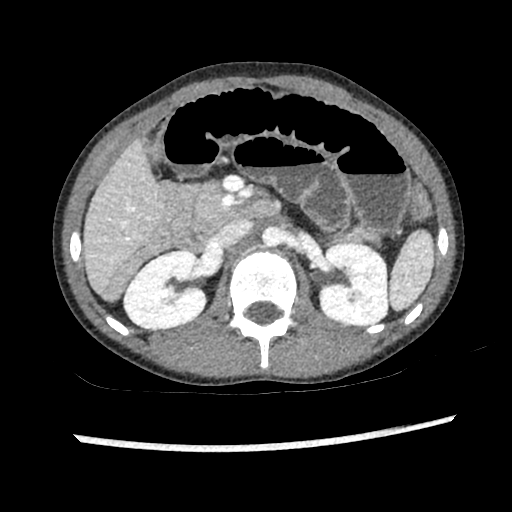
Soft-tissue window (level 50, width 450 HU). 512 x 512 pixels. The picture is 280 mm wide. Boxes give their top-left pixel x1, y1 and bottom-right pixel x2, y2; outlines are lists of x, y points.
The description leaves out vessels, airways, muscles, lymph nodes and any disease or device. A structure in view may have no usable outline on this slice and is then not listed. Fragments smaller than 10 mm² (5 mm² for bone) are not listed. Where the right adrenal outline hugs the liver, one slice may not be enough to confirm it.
Pediatric CT, axial slice, 9 y, girl, contrast-enhanced.
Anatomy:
Liver: outline [135, 140, 141, 144, 148, 170, 161, 194, 163, 208, 152, 230, 119, 264, 98, 293, 90, 283, 84, 263, 86, 215, 103, 178]. Small bowel at outline [244, 85, 324, 98, 357, 110, 376, 123, 401, 152, 410, 169, 409, 195, 400, 225, 389, 234, 356, 224, 331, 235, 321, 235, 297, 204, 269, 186, 256, 185, 244, 178, 232, 162, 230, 149, 226, 148, 199, 185, 192, 216, 180, 230, 179, 241, 185, 248, 169, 249, 149, 258, 134, 273, 117, 300, 103, 299, 100, 295, 116, 270, 162, 217, 165, 201, 157, 182, 173, 174, 162, 153, 162, 135, 170, 116, 182, 102, 220, 88]. Right kidney: outline [176, 251, 193, 253, 196, 263, 188, 277, 173, 281, 171, 286, 176, 293, 188, 287, 199, 288, 205, 296, 204, 307, 196, 317, 181, 325, 164, 329, 141, 327, 132, 321, 124, 308, 126, 289, 145, 265, 163, 254]. Large bowel: outline [167, 113, 169, 114, 162, 127, 159, 139, 159, 161, 156, 165, 151, 166, 146, 159, 142, 144, 142, 135, 144, 131, 154, 121]; outline [414, 178, 419, 178, 422, 180, 429, 194, 434, 209, 434, 213, 431, 217, 416, 223, 410, 222, 406, 218, 406, 213, 411, 199, 412, 182]. Duodenum at outline [192, 219, 201, 219, 212, 222, 223, 222, 223, 224, 208, 239, 206, 243, 197, 251, 186, 247, 181, 240, 182, 230, 184, 226]; outline [263, 199, 275, 199, 280, 205, 279, 212, 275, 215, 251, 217, 240, 217, 238, 215, 240, 211, 249, 204]. Pancreas: outline [210, 180, 217, 180, 220, 182, 221, 189, 223, 192, 223, 196, 221, 199, 222, 204, 226, 207, 235, 206, 237, 208, 237, 212, 232, 219, 211, 220, 194, 215, 194, 206, 200, 188, 205, 182]; outline [351, 228, 364, 228, 370, 230, 380, 236, 381, 242, 377, 243, 340, 241, 332, 243, 327, 246, 328, 241, 334, 235]. Vertebral canal: outline [258, 300, 266, 300, 279, 305, 284, 311, 283, 316, 279, 317, 269, 325, 260, 325, 246, 319, 243, 316, 243, 309, 247, 305]. Left kidney at outline [340, 243, 355, 243, 371, 248, 385, 263, 387, 311, 385, 316, 375, 323, 364, 326, 346, 325, 330, 318, 320, 307, 319, 293, 323, 286, 349, 285, 344, 271, 326, 255, 328, 248]. Spleen: outline [416, 229, 427, 230, 432, 237, 434, 249, 433, 269, 427, 284, 416, 300, 409, 306, 395, 311, 390, 304, 392, 270, 406, 239]. Bone: x1=70 y1=232 x2=81 y2=260; x1=106 y1=317 x2=128 y2=335; outline [254, 253, 277, 254, 283, 258, 293, 272, 296, 286, 289, 314, 292, 322, 283, 335, 270, 338, 268, 365, 265, 368, 260, 365, 259, 342, 251, 336, 244, 336, 238, 327, 230, 325, 235, 315, 230, 296, 233, 271, 242, 259] with a hole [257, 300, 272, 301, 284, 311, 284, 315, 265, 326, 245, 318, 242, 312]; x1=367 y1=324 x2=383 y2=333; x1=405 y1=304 x2=422 y2=324; x1=437 y1=228 x2=448 y2=254. Body surface (skin): outline [248, 61, 309, 64, 355, 82, 401, 113, 428, 138, 445, 162, 455, 185, 463, 223, 464, 249, 459, 279, 451, 298, 436, 320, 415, 340, 381, 363, 344, 379, 310, 385, 256, 381, 216, 387, 171, 381, 131, 363, 96, 340, 71, 311, 58, 282, 52, 245, 56, 207, 74, 162, 91, 138, 123, 110, 183, 74, 215, 64].